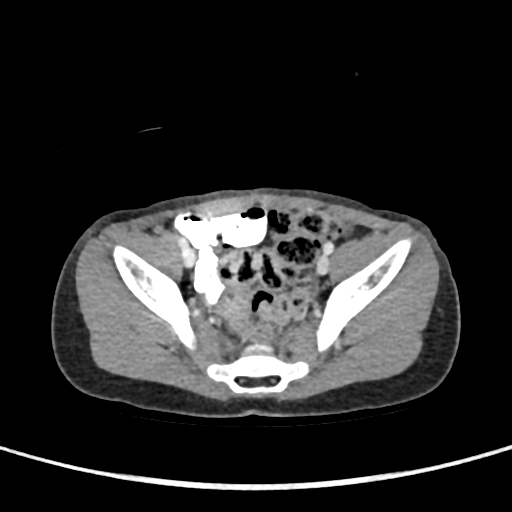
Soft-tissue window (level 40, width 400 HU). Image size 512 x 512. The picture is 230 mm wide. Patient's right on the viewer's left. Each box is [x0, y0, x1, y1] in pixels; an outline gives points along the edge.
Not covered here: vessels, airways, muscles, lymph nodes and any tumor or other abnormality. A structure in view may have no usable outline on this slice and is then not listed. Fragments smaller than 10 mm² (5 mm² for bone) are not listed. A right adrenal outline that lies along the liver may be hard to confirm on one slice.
Transverse CT slice, male, 2 years old, contrast given.
On this slice:
Small intestine at outline 254,204 265,208 264,235 250,245 240,246 222,241 214,247 217,276 224,289 216,303 208,305 204,296 196,292 193,287 194,266 198,252 175,229 173,220 185,211 215,215 235,212. The large intestine is at outline 269,208 321,210 338,216 353,231 320,245 312,267 318,282 317,292 289,322 268,322 256,315 245,328 235,333 229,330 216,311 226,287 218,273 215,249 223,243 250,247 260,242 266,235. Rectum at [247, 324, 274, 343]. Bones: outline 117,246 134,253 175,283 188,310 189,324 193,333 191,348 180,339 170,323 152,311 127,286 115,262 114,250; outline 252,355 274,357 286,364 303,362 307,365 307,372 301,377 290,380 279,392 259,391 251,393 246,391 235,392 227,383 218,381 208,374 207,369 213,364 228,365 242,357 with a hole 268,374 278,374 282,379 274,387 258,387 251,389 242,388 233,381 236,375 261,376; outline 401,240 407,240 409,248 397,273 375,297 346,322 336,338 325,349 320,350 317,332 327,302 335,287 361,271. Skin surface: outline 252,188 297,188 336,194 410,216 431,232 449,263 460,309 455,357 435,388 404,403 337,415 212,419 149,411 99,399 82,392 66,378 52,346 52,303 62,267 81,235 103,216 119,210 180,196.